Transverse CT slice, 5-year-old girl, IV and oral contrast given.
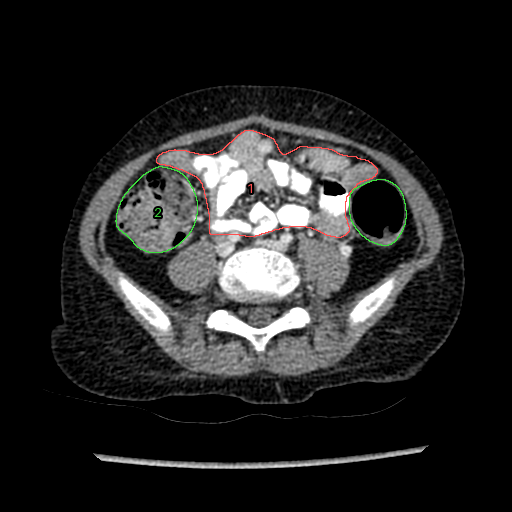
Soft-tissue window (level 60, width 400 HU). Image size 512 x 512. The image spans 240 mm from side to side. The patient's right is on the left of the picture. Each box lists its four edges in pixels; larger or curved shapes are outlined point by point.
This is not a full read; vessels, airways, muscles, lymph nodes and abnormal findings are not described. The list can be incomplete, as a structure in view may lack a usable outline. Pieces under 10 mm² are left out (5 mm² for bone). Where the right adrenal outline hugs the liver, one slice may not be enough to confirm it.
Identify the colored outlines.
1: small intestine
2: large intestine
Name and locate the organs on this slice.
Large intestine: outline (158, 166) (177, 170) (187, 178) (196, 196) (197, 214) (191, 231) (178, 245) (162, 252) (148, 252) (137, 247) (119, 230) (115, 220) (124, 194) (143, 174); outline (376, 179) (385, 179) (395, 184) (401, 191) (405, 203) (406, 218) (403, 229) (397, 239) (388, 245) (374, 243) (362, 236) (353, 225) (349, 214) (349, 197) (352, 190); about 18.4 cm² on this slice
Small intestine: outline (244, 130) (273, 138) (283, 154) (299, 146) (321, 147) (371, 162) (377, 168) (375, 176) (358, 183) (346, 197) (345, 216) (349, 231) (335, 237) (310, 227) (290, 226) (255, 236) (210, 234) (209, 214) (200, 181) (181, 169) (157, 163) (156, 158) (162, 152) (174, 149) (212, 154); about 31.3 cm² on this slice
Skeleton: outline (124, 279) (153, 302) (167, 317) (169, 323) (165, 329) (155, 326) (138, 311) (124, 293) (121, 285) (121, 282); outline (297, 306) (301, 308) (309, 308) (307, 311) (309, 321) (300, 327) (284, 329) (274, 334) (268, 339) (262, 350) (257, 350) (249, 339) (240, 334) (209, 327) (207, 324) (209, 317) (214, 312) (224, 310) (229, 315) (246, 325) (259, 329) (264, 328) (282, 318) (292, 308); outline (253, 248) (273, 249) (287, 258) (293, 265) (294, 274) (299, 278) (295, 287) (289, 292) (279, 295) (274, 291) (270, 292) (267, 290) (263, 292) (258, 289) (247, 289) (245, 284) (237, 278) (226, 278) (225, 280) (230, 286) (225, 288) (220, 282) (223, 275) (222, 270) (228, 259) (238, 252); outline (389, 280) (391, 281) (391, 288) (389, 291) (390, 292) (380, 305) (365, 319) (353, 322) (353, 317) (351, 313) (359, 302)
Outer skin contour: outline (232, 84) (304, 87) (345, 100) (404, 141) (439, 182) (451, 207) (463, 253) (463, 300) (450, 334) (414, 376) (396, 382) (334, 387) (293, 404) (258, 405) (213, 395) (152, 401) (111, 399) (82, 389) (58, 366) (52, 352) (51, 336) (59, 313) (62, 245) (75, 200) (88, 174) (136, 122) (161, 104) (194, 90)